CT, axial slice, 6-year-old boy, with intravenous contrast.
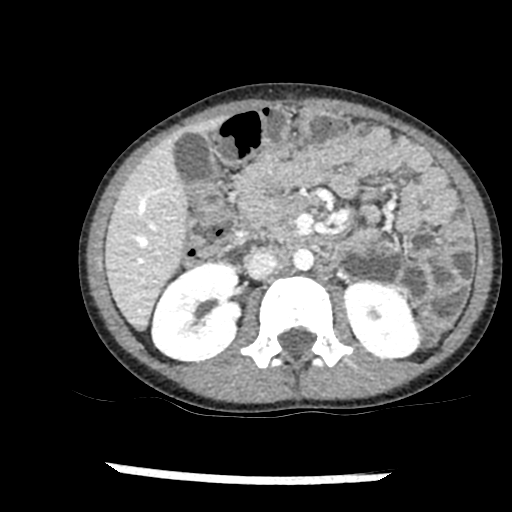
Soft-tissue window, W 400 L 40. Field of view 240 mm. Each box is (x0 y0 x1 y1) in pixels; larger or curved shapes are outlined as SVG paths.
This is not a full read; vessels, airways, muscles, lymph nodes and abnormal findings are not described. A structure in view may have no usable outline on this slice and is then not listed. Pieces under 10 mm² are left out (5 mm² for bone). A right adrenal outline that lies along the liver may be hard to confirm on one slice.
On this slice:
- Liver: outline M220 115L227 116L212 128H186L172 140L170 158L185 199L181 258L176 272L158 294L145 329L140 332L120 311L106 272V234L116 201L134 167L158 142L181 126Z
- Gallbladder: (172 130 216 186)
- Duodenum: outline M257 233L329 236L335 237L343 245L337 259L332 261L303 246L285 255L277 254L268 249H256L247 256L244 268L240 272L229 263L217 259L218 254L225 247Z
- Small bowel: outline M362 122L380 124L397 135L414 138L448 173L467 208L474 231V271L469 282L412 307L392 285L369 280L354 281L334 268L332 264L342 255L357 219L360 199L346 200L325 185L298 190L306 196L321 198L327 215L320 219L308 212L299 215L295 220V233L240 229L236 178L264 150L283 149L289 158H294L343 142Z
- Large bowel: outline M284 101L311 104L342 116L353 124V132L339 142L292 157L283 147L261 150L234 178L228 201L237 211L235 236L218 251L215 261L185 269L181 263L187 200L182 183L207 187L218 177L214 149L207 132L234 112Z; outline M466 284L470 285V291L453 326L442 334L435 345L428 348L419 347L422 341V332L415 319L417 309L422 304Z
- Right kidney: outline M210 263L226 264L237 275V287L228 297L241 309L235 337L223 350L207 359L185 361L170 357L158 350L152 340L151 326L158 300L179 276Z
- Left kidney: outline M361 282L388 286L405 299L420 333L419 343L411 353L393 359L380 357L368 351L357 339L346 312L344 293L349 286Z
- Bone: outline M295 276L309 278L325 290L331 306L334 335L341 344L351 347L352 351L329 366L312 350L317 339L316 333L302 325L292 326L277 335L281 350L270 358L266 367H259L241 349L252 344L258 337L260 308L267 291L276 281Z; (272 359 280 365); (314 359 322 365)
- Body surface (skin): outline M270 82L340 87L377 98L407 112L439 133L464 157L489 197L501 242V281L495 308L482 336L468 355L441 379L414 395L355 409L259 413L213 411L184 403L145 384L116 359L92 324L80 286L79 242L92 198L110 166L138 137L187 106L231 88Z